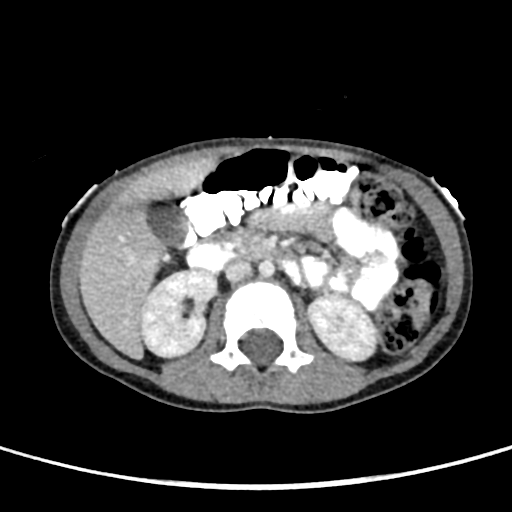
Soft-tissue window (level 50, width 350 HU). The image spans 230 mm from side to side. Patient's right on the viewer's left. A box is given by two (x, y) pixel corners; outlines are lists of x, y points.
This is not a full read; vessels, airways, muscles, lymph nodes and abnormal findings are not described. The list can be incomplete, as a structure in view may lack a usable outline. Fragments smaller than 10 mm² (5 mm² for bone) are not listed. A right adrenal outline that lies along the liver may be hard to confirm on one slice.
Axial CT image, 2-year-old male, contrast given.
Structures:
Liver: outline (204, 158) (214, 158) (215, 161) (189, 191) (178, 193) (172, 189) (161, 189) (152, 193) (143, 204) (143, 227) (164, 250) (141, 304) (139, 334) (142, 357) (135, 358) (109, 341) (88, 312) (80, 279) (84, 244) (103, 212) (133, 183) (158, 170); area 21.5 cm². The right kidney is at outline (184, 270) (211, 273) (216, 279) (217, 290) (205, 305) (205, 326) (197, 345) (184, 354) (162, 357) (150, 350) (144, 342) (140, 323) (142, 308) (150, 291) (161, 280); area 10.0 cm². Gallbladder at outline (160, 191) (171, 191) (175, 194) (177, 205) (187, 222) (187, 233) (185, 238) (179, 243) (167, 244) (159, 241) (151, 235) (144, 223) (144, 209) (146, 202) (153, 194); area 3.7 cm². Large bowel at outline (252, 147) (331, 156) (354, 164) (360, 170) (375, 172) (401, 189) (404, 198) (414, 208) (413, 222) (425, 237) (428, 252) (440, 264) (444, 274) (433, 318) (409, 348) (396, 355) (385, 353) (376, 328) (380, 306) (401, 280) (403, 262) (396, 233) (386, 224) (363, 216) (348, 202) (334, 204) (315, 199) (308, 204) (291, 201) (278, 206) (269, 203) (244, 212) (237, 225) (225, 225) (198, 237) (183, 249) (176, 247) (186, 240) (189, 232) (189, 222) (180, 200) (201, 183) (219, 160); area 35.1 cm². Duodenum at outline (221, 232) (238, 234) (249, 245) (249, 253) (229, 259) (218, 271) (210, 271) (189, 266) (186, 262) (186, 253) (188, 249) (199, 240); (279, 254)-(301, 285); area 4.4 cm². Pancreas: outline (245, 227) (250, 228) (258, 233) (261, 236) (263, 245) (271, 249) (273, 251) (273, 254) (268, 257) (256, 257) (252, 253) (251, 245) (240, 233) (240, 230); area 1.0 cm². Vertebral canal at outline (254, 332) (266, 332) (273, 335) (278, 340) (280, 347) (279, 352) (276, 357) (271, 361) (266, 363) (256, 363) (249, 359) (243, 353) (241, 348) (243, 339) (248, 334). The small bowel is at outline (317, 201) (348, 206) (365, 220) (382, 224) (392, 232) (397, 243) (398, 279) (375, 312) (342, 294) (314, 296) (310, 292) (303, 280) (300, 256) (319, 256) (334, 270) (341, 254) (337, 247) (308, 234) (258, 231) (246, 222) (249, 213) (257, 209) (280, 208) (292, 203) (309, 206); area 17.6 cm². The left kidney is at outline (325, 295) (340, 295) (351, 299) (370, 318) (375, 329) (376, 345) (374, 351) (366, 359) (353, 361) (336, 355) (314, 331) (308, 318) (307, 309) (313, 300); area 6.8 cm². Spleen at outline (420, 280) (425, 282) (428, 288) (428, 312) (424, 323) (420, 327) (417, 327) (415, 322) (415, 314) (420, 306) (420, 301) (416, 295) (416, 287) (417, 283); area 1.0 cm². The bone is at outline (256, 282) (280, 287) (291, 303) (296, 323) (295, 344) (301, 352) (313, 357) (309, 363) (301, 365) (294, 372) (286, 365) (275, 362) (284, 349) (284, 341) (267, 327) (252, 327) (237, 339) (237, 348) (249, 363) (238, 364) (230, 370) (211, 359) (213, 354) (221, 352) (226, 347) (226, 304) (239, 288). Body surface (skin): outline (212, 138) (261, 142) (307, 139) (357, 146) (406, 164) (443, 186) (461, 211) (472, 265) (468, 314) (458, 338) (447, 353) (424, 374) (393, 391) (350, 407) (316, 414) (267, 409) (217, 413) (181, 409) (127, 387) (78, 357) (60, 334) (50, 302) (52, 255) (66, 215) (91, 187) (114, 172) (174, 146).